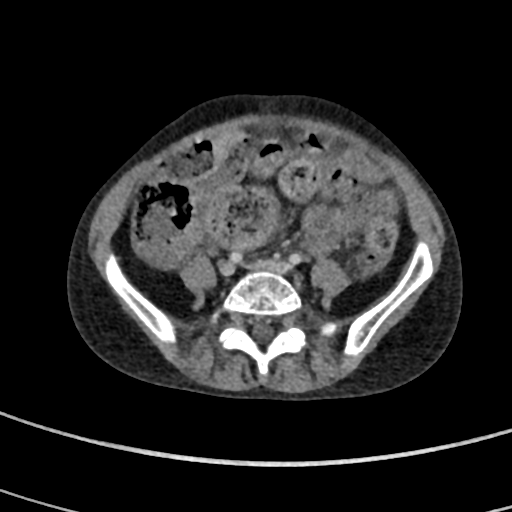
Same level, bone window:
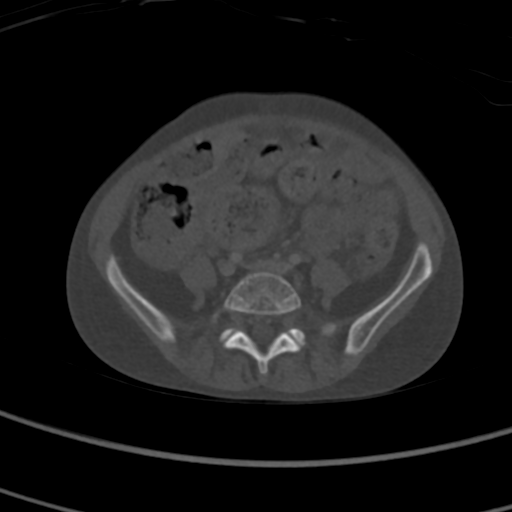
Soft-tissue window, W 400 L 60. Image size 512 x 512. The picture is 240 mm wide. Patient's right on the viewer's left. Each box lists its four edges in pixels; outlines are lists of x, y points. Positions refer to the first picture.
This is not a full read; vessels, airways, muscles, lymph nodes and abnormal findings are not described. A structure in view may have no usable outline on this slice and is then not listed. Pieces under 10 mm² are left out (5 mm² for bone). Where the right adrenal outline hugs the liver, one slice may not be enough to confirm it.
Transverse CT slice, 4 y, female, with contrast.
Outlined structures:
Small bowel: outline (348, 146) (366, 154) (391, 177) (381, 185) (396, 191) (399, 213) (387, 211) (373, 213) (363, 221) (360, 230) (353, 237) (344, 241) (316, 239) (301, 227) (305, 210) (311, 206) (324, 204) (347, 205) (361, 193) (360, 177) (342, 155). The large bowel is at outline (227, 127) (241, 128) (257, 136) (317, 132) (354, 170) (360, 191) (347, 203) (304, 204) (279, 192) (277, 169) (267, 181) (253, 179) (246, 174) (239, 184) (241, 186) (266, 186) (279, 200) (277, 227) (265, 245) (252, 250) (229, 250) (207, 234) (194, 256) (179, 270) (164, 272) (150, 267) (137, 257) (130, 245) (131, 202) (140, 181) (157, 163) (184, 144) (206, 132); outline (380, 213) (391, 216) (398, 223) (399, 232) (397, 241) (388, 261) (366, 278) (359, 279) (351, 268) (350, 256) (357, 252) (363, 243) (365, 222) (369, 218). Bone at outline (111, 256) (114, 258) (125, 280) (169, 321) (174, 336) (173, 341) (162, 340) (159, 338) (112, 286) (106, 273) (106, 265); outline (228, 328) (233, 328) (244, 332) (254, 343) (258, 351) (264, 355) (267, 353) (273, 341) (282, 332) (286, 332) (290, 328) (297, 328) (303, 333) (304, 343) (298, 351) (285, 351) (271, 358) (267, 363) (267, 371) (265, 373) (261, 373) (258, 362) (250, 354) (242, 349) (226, 348) (223, 345) (224, 343) (221, 341) (220, 336); outline (261, 272) (271, 272) (286, 281) (296, 293) (300, 305) (291, 311) (277, 314) (241, 312) (224, 306) (226, 299) (241, 280) (249, 275); outline (420, 243) (427, 246) (431, 259) (432, 272) (429, 277) (385, 317) (361, 351) (355, 355) (346, 353) (345, 349) (351, 325) (360, 316) (383, 301) (397, 287) (408, 271). The body surface (skin) is at outline (232, 93) (308, 94) (342, 104) (386, 134) (433, 188) (449, 217) (459, 249) (461, 308) (455, 330) (444, 351) (417, 377) (386, 393) (358, 399) (302, 403) (227, 399) (164, 387) (127, 375) (100, 358) (79, 333) (68, 303) (67, 270) (74, 233) (89, 201) (100, 186) (158, 130) (196, 104).